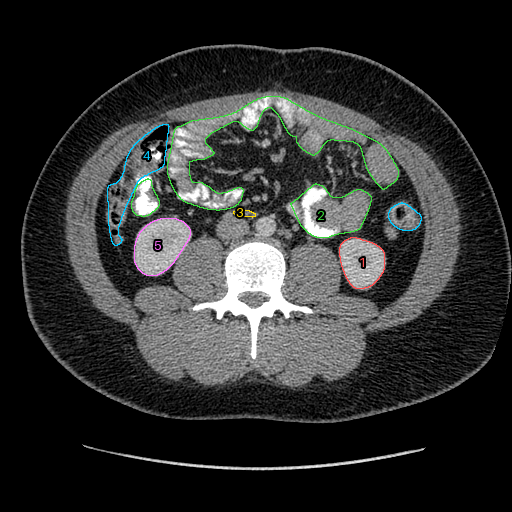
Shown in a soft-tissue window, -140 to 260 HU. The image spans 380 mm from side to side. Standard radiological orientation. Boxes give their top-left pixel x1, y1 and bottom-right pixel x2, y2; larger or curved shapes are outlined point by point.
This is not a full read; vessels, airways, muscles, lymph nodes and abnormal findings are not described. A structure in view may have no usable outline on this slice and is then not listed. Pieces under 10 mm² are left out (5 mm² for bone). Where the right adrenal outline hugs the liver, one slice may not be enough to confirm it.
Axial CT, 14 y, girl, IV and oral contrast given.
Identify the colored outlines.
1: left kidney
2: small intestine
3: duodenum
4: large intestine
5: right kidney
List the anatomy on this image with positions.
Large intestine: outline [162, 124, 168, 124, 169, 126, 164, 164, 137, 182, 118, 227, 118, 234, 122, 240, 119, 244, 114, 245, 111, 241, 108, 225, 107, 187, 115, 183, 122, 175, 126, 157, 133, 145, 145, 134]; x1=388 y1=202 x2=421 y2=230. Small intestine at x1=131 y1=178 x2=159 y2=216; outline [265, 96, 287, 98, 322, 118, 377, 141, 393, 159, 398, 169, 397, 179, 382, 189, 368, 172, 360, 147, 352, 141, 331, 139, 314, 155, 306, 152, 268, 107, 253, 130, 233, 121, 212, 132, 205, 142, 214, 153, 189, 162, 193, 182, 202, 182, 218, 193, 241, 187, 243, 192, 238, 204, 216, 210, 180, 199, 167, 174, 174, 129, 191, 120, 230, 114]; outline [315, 183, 322, 185, 333, 197, 344, 196, 356, 189, 361, 189, 371, 196, 368, 211, 359, 229, 329, 237, 316, 237, 300, 225, 290, 203]. The right kidney is at x1=134 y1=218 x2=190 y2=275. Duodenum: x1=233 y1=208 x2=255 y2=217. The left kidney is at x1=339 y1=237 x2=384 y2=288. The bones are at outline [252, 242, 273, 246, 281, 253, 285, 265, 280, 288, 283, 298, 288, 303, 307, 307, 311, 311, 307, 313, 299, 309, 290, 310, 289, 316, 286, 317, 281, 310, 275, 309, 271, 317, 262, 316, 258, 324, 254, 358, 251, 356, 250, 324, 244, 314, 234, 315, 228, 309, 219, 319, 216, 316, 217, 311, 212, 307, 193, 309, 198, 304, 216, 302, 224, 297, 228, 290, 225, 275, 226, 258, 237, 247] with a hole [244, 291, 261, 291, 270, 299, 257, 308, 249, 307, 237, 298]. The skin surface is at outline [216, 44, 268, 48, 321, 47, 357, 54, 412, 82, 455, 123, 493, 189, 511, 250, 510, 294, 491, 354, 476, 373, 452, 389, 419, 403, 346, 421, 176, 419, 145, 413, 103, 395, 76, 378, 48, 351, 32, 326, 26, 309, 20, 251, 28, 201, 48, 157, 71, 124, 115, 84, 177, 52].